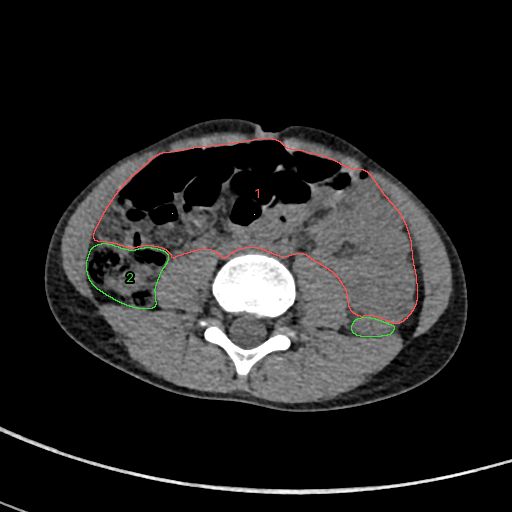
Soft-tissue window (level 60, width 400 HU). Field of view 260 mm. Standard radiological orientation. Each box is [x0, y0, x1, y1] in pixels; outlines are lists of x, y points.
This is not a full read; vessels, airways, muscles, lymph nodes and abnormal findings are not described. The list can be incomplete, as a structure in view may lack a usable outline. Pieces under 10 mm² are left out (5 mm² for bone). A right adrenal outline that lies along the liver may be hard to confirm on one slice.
CT, axial slice, boy, 8 years old.
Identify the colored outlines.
1: small intestine
2: large intestine
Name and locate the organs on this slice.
| Structure | Location |
|---|---|
| Small intestine | outline 258,138 276,139 288,148 319,154 345,166 363,169 371,175 401,214 411,240 417,300 407,318 392,323 373,315 353,313 339,279 302,253 279,256 260,248 245,247 224,258 210,249 198,249 173,258 157,246 130,248 94,240 94,230 114,195 155,155 |
| Large intestine | outline 101,243 129,250 151,247 168,254 167,263 155,286 154,307 137,308 126,305 106,295 91,283 86,271 86,260 90,249; [351, 317, 394, 336] |
| Skeleton | outline 212,326 218,328 234,345 243,350 256,348 270,338 279,334 284,335 290,341 290,344 285,349 268,352 257,360 247,373 239,374 233,360 225,349 205,338 205,331; outline 249,254 273,258 291,275 295,292 293,302 278,315 259,315 245,310 228,311 220,304 213,292 214,281 221,269 230,260 |
| Outer skin contour | outline 215,118 240,118 268,131 311,126 331,132 395,175 424,202 457,251 467,294 463,334 442,369 412,389 372,403 323,411 285,411 235,401 191,397 162,389 106,363 63,330 47,300 45,264 52,234 66,208 89,182 114,162 182,128 |